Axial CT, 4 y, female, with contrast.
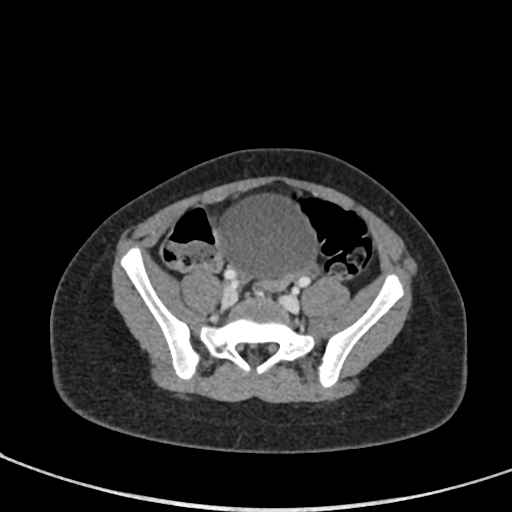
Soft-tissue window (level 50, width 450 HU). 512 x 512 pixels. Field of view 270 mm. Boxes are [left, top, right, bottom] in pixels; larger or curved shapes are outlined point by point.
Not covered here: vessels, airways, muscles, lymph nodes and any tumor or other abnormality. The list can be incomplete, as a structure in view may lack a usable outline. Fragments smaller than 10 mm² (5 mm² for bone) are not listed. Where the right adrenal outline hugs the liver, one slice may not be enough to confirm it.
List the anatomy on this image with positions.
[{"structure": "small intestine", "location": ["outline 164,240 179,245 189,245 194,242 200,242 212,247 218,245 223,251 225,257 222,271 220,273 215,273 208,269 199,269 186,273 171,269 163,262 159,254 160,245"], "area": "4.8 cm²"},
{"structure": "large intestine", "location": ["outline 195,204 202,205 207,212 215,237 215,242 213,245 199,240 194,240 189,243 178,243 171,241 167,237 178,217 189,207", "[222, 199, 232, 209]", "outline 314,263 316,263 321,270 321,275 317,278 313,278 309,275 300,276 293,280 282,290 256,290 251,288 253,282 257,279 272,279 287,276 301,271", "outline 293,191 349,208 366,222 373,241 373,254 368,267 363,272 349,279 336,279 326,274 322,267 325,257 318,250 315,230 299,205 290,197"], "area": "17.6 cm²"},
{"structure": "urinary bladder", "location": ["outline 261,194 274,194 291,200 311,226 316,239 316,253 312,262 302,269 274,277 256,277 237,267 226,255 220,238 222,218 239,202"], "area": "17.7 cm²"},
{"structure": "bones", "location": ["outline 132,248 139,250 147,278 159,300 189,330 189,343 198,357 194,372 189,378 181,378 176,373 172,355 160,325 121,264 122,258", "outline 241,319 258,324 282,324 298,335 310,336 313,339 313,345 302,355 291,360 280,359 259,373 257,368 273,356 280,345 276,341 238,342 234,349 248,365 249,369 245,370 229,358 212,355 200,336 203,327 217,330", "outline 389,275 397,277 403,294 351,347 341,365 335,382 327,387 324,386 320,381 320,367 323,363 329,340 355,323 368,310"]},
{"structure": "skin surface", "location": ["outline 250,148 307,149 344,160 384,186 431,236 461,295 467,328 465,392 456,411 441,426 417,439 371,450 291,455 228,453 167,445 118,433 84,419 60,397 50,364 50,314 58,283 78,249 110,215 154,186 211,158"]}]